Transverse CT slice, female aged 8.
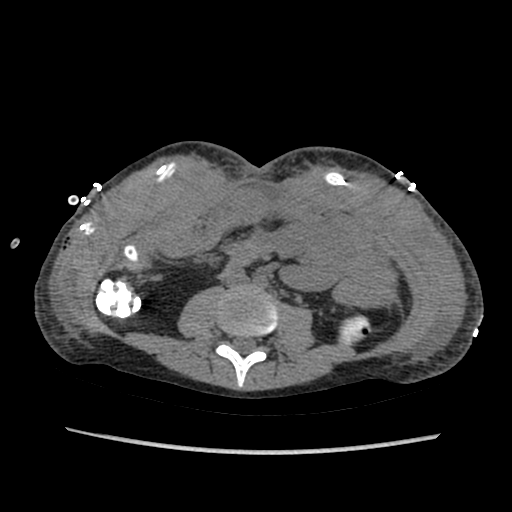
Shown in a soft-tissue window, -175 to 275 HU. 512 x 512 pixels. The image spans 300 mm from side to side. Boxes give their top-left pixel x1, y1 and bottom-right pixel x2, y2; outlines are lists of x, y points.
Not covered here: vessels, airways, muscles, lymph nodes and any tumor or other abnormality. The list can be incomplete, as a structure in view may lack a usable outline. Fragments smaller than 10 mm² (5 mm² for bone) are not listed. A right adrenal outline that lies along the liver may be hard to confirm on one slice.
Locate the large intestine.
Outline [110, 275, 119, 276, 127, 280, 138, 291, 142, 304, 141, 309, 134, 316, 124, 319, 114, 318, 104, 315, 95, 307, 94, 297, 98, 284, 103, 278]; outline [352, 315, 362, 315, 367, 317, 370, 321, 370, 331, 364, 340, 359, 344, 343, 343, 337, 340, 333, 335, 334, 329, 337, 324, 344, 318].
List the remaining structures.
Small intestine: outline [250, 182, 288, 186, 357, 219, 381, 244, 398, 269, 399, 289, 393, 303, 382, 308, 355, 307, 335, 302, 330, 297, 332, 287, 321, 292, 309, 292, 285, 285, 277, 273, 280, 268, 296, 263, 291, 259, 278, 262, 258, 260, 242, 272, 224, 278, 218, 276, 229, 255, 217, 250, 202, 251, 179, 260, 161, 254, 151, 268, 142, 272, 131, 271, 123, 264, 122, 254, 131, 262, 138, 260, 134, 237, 167, 209, 218, 188]
Skeleton: outline [221, 345, 229, 346, 237, 352, 242, 359, 245, 359, 255, 351, 262, 351, 265, 354, 265, 358, 260, 361, 254, 362, 247, 369, 242, 384, 239, 385, 236, 369, 233, 363, 227, 357, 220, 355, 216, 351, 217, 348]; x1=265 y1=322 x2=275 y2=331
Outer skin contour: outline [186, 140, 217, 144, 257, 164, 298, 148, 343, 148, 374, 160, 405, 184, 414, 186, 457, 235, 479, 279, 483, 314, 475, 338, 465, 354, 444, 373, 417, 383, 368, 379, 268, 399, 211, 395, 103, 365, 78, 365, 61, 357, 42, 334, 34, 311, 36, 282, 54, 239, 78, 206, 88, 203, 95, 186, 143, 156]